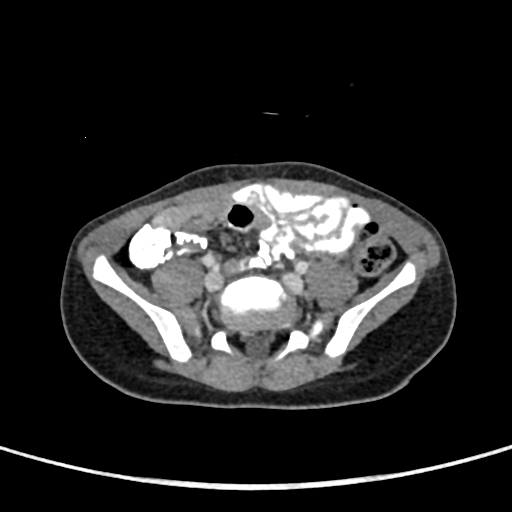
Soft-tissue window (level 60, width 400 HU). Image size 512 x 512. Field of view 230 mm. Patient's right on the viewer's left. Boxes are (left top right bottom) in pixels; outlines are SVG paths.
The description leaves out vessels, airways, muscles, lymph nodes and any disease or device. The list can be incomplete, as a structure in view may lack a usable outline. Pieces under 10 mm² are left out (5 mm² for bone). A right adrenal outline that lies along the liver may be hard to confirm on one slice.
CT, axial slice, 2 y, male, contrast given.
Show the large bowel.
At (128 223 173 269); (353 220 397 276).
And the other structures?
Small bowel: outline M257 182L295 192L342 196L361 206L371 217L357 228L349 261L297 255L291 260L281 257L268 268L227 276L222 271L225 260L259 251L257 230L251 229L244 234L230 227H213L206 233L205 249L174 256L173 231L150 221L165 208L214 198Z
Bone: outline M102 255L116 275L134 293L150 304L164 309L174 316L183 340L191 354L187 360L179 361L171 356L154 321L140 305L129 296L97 280L93 276L95 262L97 258Z; (212 331 230 352); (221 276 285 313); (277 331 308 358); outline M407 263L412 264L414 267V280L390 292L378 300L370 308L357 325L342 353L334 357L326 353V347L336 333L338 323L343 314L349 309L379 293L394 280Z
Body surface (skin): outline M278 161L312 163L343 173L399 200L435 228L451 263L456 298L453 326L439 352L395 393L368 403L325 409H218L153 403L129 396L95 375L73 349L61 316L64 267L70 246L79 231L98 216L200 168Z